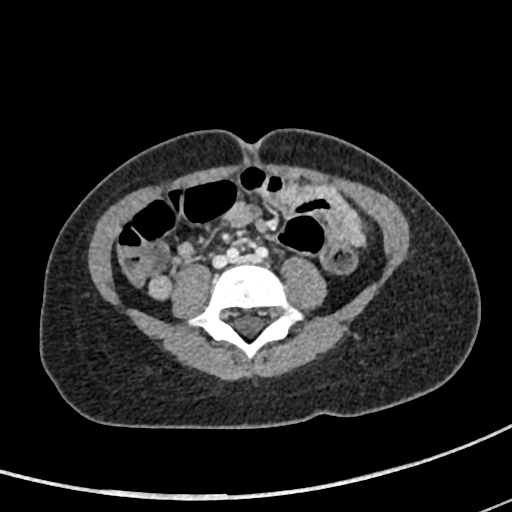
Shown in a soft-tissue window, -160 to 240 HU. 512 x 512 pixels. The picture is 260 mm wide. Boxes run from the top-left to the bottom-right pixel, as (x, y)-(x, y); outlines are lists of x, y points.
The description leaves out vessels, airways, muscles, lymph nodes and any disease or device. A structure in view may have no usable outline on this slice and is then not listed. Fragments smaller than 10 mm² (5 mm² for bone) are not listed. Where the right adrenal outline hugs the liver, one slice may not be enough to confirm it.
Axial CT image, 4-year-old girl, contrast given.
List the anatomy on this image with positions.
Large bowel: outline (217, 179) (235, 182) (238, 188) (235, 203) (217, 218) (200, 226) (190, 224) (182, 213) (178, 221) (176, 214) (175, 228) (168, 239) (170, 253) (166, 267) (149, 277) (143, 287) (134, 286) (122, 270) (117, 251) (118, 235) (125, 222) (139, 208) (156, 198) (170, 206) (166, 191) (171, 188) (185, 188); (263, 214)-(325, 256)
Small bowel: (148, 274)-(171, 300); (178, 241)-(194, 259); (223, 200)-(263, 227); outline (251, 164) (292, 182) (330, 184) (338, 190) (359, 215) (366, 235) (364, 247) (352, 247) (358, 258) (354, 271) (340, 275) (331, 273) (323, 266) (321, 256) (325, 248) (326, 231) (313, 215) (296, 213) (284, 218) (278, 208) (260, 195) (243, 190) (237, 173)
Bone: outline (243, 265) (264, 268) (275, 276) (282, 286) (288, 308) (296, 310) (301, 316) (289, 325) (284, 337) (265, 342) (250, 357) (236, 344) (224, 339) (217, 340) (203, 326) (191, 322) (206, 310) (223, 275) with a hole (236, 305) (242, 307) (281, 305) (290, 313) (271, 324) (248, 345) (218, 318) (222, 308)
Body surface (skin): outline (282, 128) (314, 130) (362, 148) (412, 184) (448, 222) (469, 257) (480, 294) (477, 335) (462, 365) (443, 385) (407, 403) (366, 415) (320, 417) (284, 427) (227, 431) (133, 429) (101, 425) (83, 417) (55, 388) (46, 373) (39, 349) (46, 265) (68, 217) (104, 177) (131, 157) (164, 140) (208, 129) (256, 138)